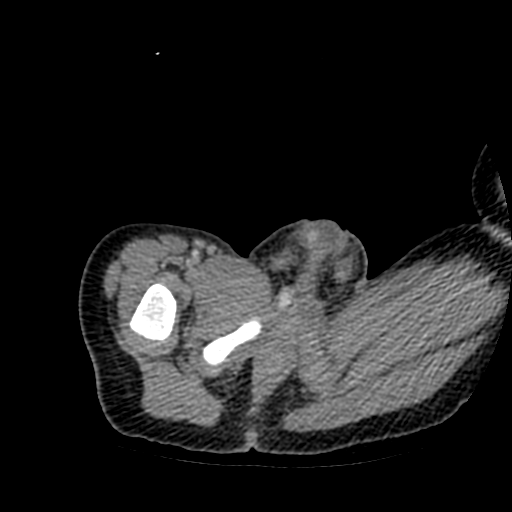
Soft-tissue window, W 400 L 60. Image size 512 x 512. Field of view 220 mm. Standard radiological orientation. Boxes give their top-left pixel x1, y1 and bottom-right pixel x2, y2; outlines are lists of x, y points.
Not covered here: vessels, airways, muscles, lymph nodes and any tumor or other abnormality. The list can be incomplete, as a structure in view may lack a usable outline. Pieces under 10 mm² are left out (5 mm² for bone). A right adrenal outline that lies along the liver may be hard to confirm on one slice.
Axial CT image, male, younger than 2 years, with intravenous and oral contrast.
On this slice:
- Right proximal femur: outline [153, 283, 163, 284, 173, 294, 176, 300, 173, 328, 170, 336, 163, 341, 146, 339, 134, 332, 129, 326, 130, 319, 137, 305, 146, 290]
- Gonads (testes): outline [286, 247, 290, 247, 293, 249, 301, 258, 301, 262, 293, 269, 275, 273, 270, 268, 269, 260]; outline [347, 255, 352, 255, 355, 258, 359, 274, 357, 277, 353, 279, 337, 282, 334, 278, 334, 264, 337, 260]
- Other bones: outline [252, 320, 255, 320, 260, 326, 259, 331, 253, 337, 236, 345, 223, 360, 218, 363, 211, 364, 204, 358, 203, 351, 205, 347, 218, 338, 234, 332, 243, 324]
- Skin surface: outline [485, 149, 495, 166, 507, 211, 511, 238, 508, 289, 485, 367, 471, 392, 450, 415, 390, 441, 369, 443, 360, 440, 317, 453, 192, 449, 123, 433, 110, 421, 102, 405, 98, 369, 86, 342, 79, 313, 82, 278, 93, 250, 109, 232, 138, 223, 192, 228, 214, 235, 235, 256, 244, 259, 285, 226, 301, 220, 329, 220, 361, 243, 367, 260, 367, 276, 375, 278, 411, 256, 422, 242, 439, 232, 480, 220, 472, 201, 471, 184, 474, 167]